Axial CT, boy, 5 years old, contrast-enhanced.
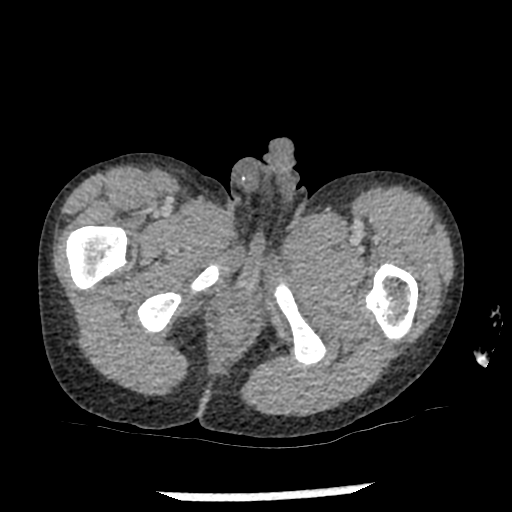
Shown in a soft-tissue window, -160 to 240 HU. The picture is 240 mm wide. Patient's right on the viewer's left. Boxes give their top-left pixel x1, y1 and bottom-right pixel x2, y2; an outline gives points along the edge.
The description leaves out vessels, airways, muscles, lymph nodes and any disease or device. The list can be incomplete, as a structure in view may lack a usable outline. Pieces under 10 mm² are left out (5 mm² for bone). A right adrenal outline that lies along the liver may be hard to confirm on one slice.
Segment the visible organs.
Rectum: x1=219 y1=307 x2=247 y2=342
Gonads (testes): x1=234 y1=158 x2=259 y2=191; x1=275 y1=172 x2=294 y2=195
Right proximal femur: outline [87, 226, 120, 228, 125, 235, 125, 251, 124, 263, 91, 285, 82, 288, 77, 285, 72, 277, 67, 254, 67, 242, 73, 232]
Left proximal femur: outline [387, 264, 408, 273, 414, 279, 417, 287, 416, 303, 410, 323, 406, 331, 396, 338, 391, 338, 386, 334, 367, 303, 367, 297, 374, 287, 376, 274]
Other bones: x1=138 y1=292 x2=180 y2=331; x1=192 y1=265 x2=218 y2=290; outline [282, 284, 290, 291, 297, 311, 302, 319, 319, 338, 325, 348, 323, 356, 316, 362, 305, 364, 299, 361, 295, 356, 294, 337, 291, 325, 280, 307, 275, 295, 276, 289]
Outer skin contour: outline [277, 141, 290, 145, 298, 173, 308, 186, 320, 186, 360, 172, 393, 171, 421, 180, 446, 203, 461, 239, 463, 286, 451, 329, 432, 362, 400, 394, 366, 417, 334, 431, 292, 439, 242, 437, 194, 425, 145, 429, 110, 421, 82, 408, 66, 393, 52, 371, 40, 321, 40, 237, 57, 195, 84, 169, 118, 156, 160, 154, 184, 162, 209, 176, 221, 178, 234, 168, 232, 165, 239, 158, 255, 156]